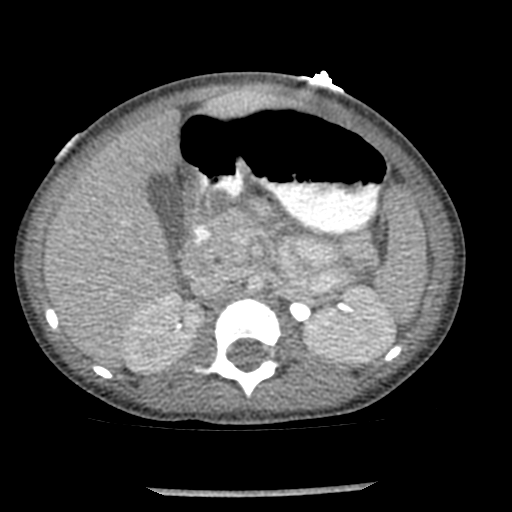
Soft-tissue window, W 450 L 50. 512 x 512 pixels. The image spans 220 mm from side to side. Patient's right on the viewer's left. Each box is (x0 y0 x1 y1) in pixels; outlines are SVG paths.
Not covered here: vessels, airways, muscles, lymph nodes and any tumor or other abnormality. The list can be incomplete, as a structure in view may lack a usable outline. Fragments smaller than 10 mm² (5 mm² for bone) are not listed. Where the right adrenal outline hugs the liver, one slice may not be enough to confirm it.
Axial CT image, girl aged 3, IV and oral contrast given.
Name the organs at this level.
Spinal canal, liver, gallbladder, spleen, stomach, pancreas, duodenum, small intestine, right kidney and left kidney.
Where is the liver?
Outline M173 111L179 113L175 133L166 155L147 175L145 187L163 232L176 281L130 310L119 334L120 362L115 366L104 365L82 352L58 320L44 276L48 231L67 189L106 145L128 130Z; outline M242 91L277 96L283 100V103L279 106L261 107L228 116H222L217 113L211 112L205 106V103L209 98Z; about 40.7 cm² on this slice.
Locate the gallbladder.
Outline M155 172H163L170 178L179 190L184 202L185 238L181 252L176 258H174L170 252L164 229L147 188L148 179L151 174Z; about 3.7 cm² on this slice.
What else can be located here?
- Spinal canal: outline M243 338H252L260 342L263 346L264 357L260 364L254 367L244 368L238 366L229 358L228 349L230 345L233 342Z
- Spleen: outline M397 183L407 184L413 192L421 213L427 248V278L423 299L416 318L406 325L398 323L392 309L373 285V279L386 254L388 240L384 191Z; about 9.8 cm² on this slice
- Stomach: outline M275 108H300L327 117L358 132L387 156L389 172L379 193L376 212L369 223L340 235L312 231L293 220L266 187L250 182L241 193L230 197L206 186L182 159L178 131L186 117L202 113L233 118Z; about 33.5 cm² on this slice
- Pancreas: outline M238 204L249 214L257 225H243L235 228L231 232V240L243 251L246 256L245 263L243 265H223L216 260L213 223L214 219L219 214Z; outline M366 229L370 230L371 232V236L377 251L379 262L378 265L372 269L362 270L354 266L348 260L342 249L340 241L344 236L348 234Z; about 5.1 cm² on this slice
- Duodenum: outline M193 175L205 188L217 195L211 213L214 260L203 273L186 276L180 269V260L187 239V198Z; about 4.7 cm² on this slice
- Small intestine: outline M248 194H256L270 201L294 233L305 232L336 241L347 264L361 275L359 279L319 294H304L289 287L280 273L273 238L244 199Z; about 9.0 cm² on this slice
- Right kidney: outline M166 293L179 294L199 306L203 313L201 320L191 345L181 358L159 371L136 373L127 367L123 358L124 331L137 306Z; about 8.9 cm² on this slice
- Left kidney: outline M357 285L371 289L388 309L396 327L393 344L375 359L362 363L339 362L319 355L304 342L303 327L306 319L326 306H333L344 316L350 317L354 308L342 296L349 288Z; about 9.3 cm² on this slice
- Skeleton: (46 309 57 328); (93 366 111 378); outline M244 299H252L268 307L277 319L280 332L273 345L265 344L253 337H239L225 351L226 358L236 368L246 373L257 369L268 360L276 364L274 372L257 383L249 395L236 379L224 377L215 371L196 370L197 368L199 370L208 369L216 358L215 330L221 313L230 304Z; (385 346 400 360)
- Outer skin contour: outline M241 71L323 76L373 109L404 135L442 183L461 225L465 267L459 304L445 337L430 357L395 389L357 411L329 418L267 425L169 422L137 417L78 386L52 363L39 346L25 318L16 288L14 252L18 228L32 196L59 152L102 115L163 84L203 74Z